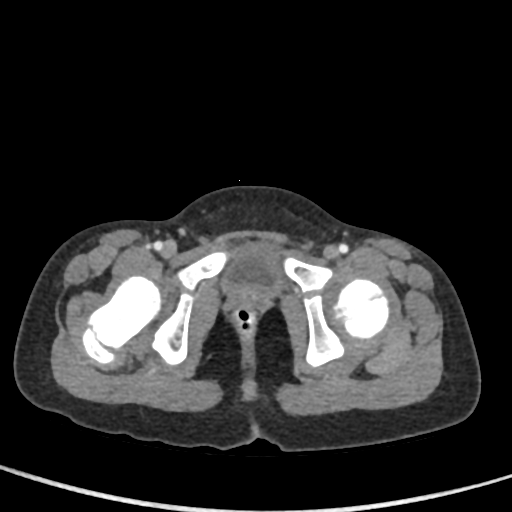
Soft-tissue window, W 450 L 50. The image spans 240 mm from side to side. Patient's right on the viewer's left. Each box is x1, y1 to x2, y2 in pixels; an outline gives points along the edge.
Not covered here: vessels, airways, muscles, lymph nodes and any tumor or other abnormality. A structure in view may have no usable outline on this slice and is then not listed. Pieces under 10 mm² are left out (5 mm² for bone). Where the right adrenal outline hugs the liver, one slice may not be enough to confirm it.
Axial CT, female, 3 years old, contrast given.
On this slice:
Bladder at outline [245, 249, 268, 250, 282, 257, 283, 282, 276, 292, 263, 296, 242, 297, 230, 295, 222, 290, 222, 277, 229, 258, 234, 253]. Rectum at x1=232 y1=306 x2=256 y2=343. Upper right femur: outline [131, 275, 143, 276, 156, 284, 161, 295, 161, 309, 149, 324, 114, 352, 110, 362, 99, 363, 84, 349, 82, 336, 87, 327, 87, 319, 95, 310, 108, 302, 120, 284]. Head of the left femur: outline [357, 279, 366, 279, 373, 282, 386, 296, 388, 309, 387, 323, 380, 333, 369, 339, 344, 330, 335, 320, 335, 305, 343, 287]. Remaining bones: outline [184, 293, 192, 297, 187, 328, 187, 352, 184, 359, 179, 363, 169, 364, 152, 346, 152, 343, 155, 338, 155, 333, 175, 312, 181, 296]; outline [216, 252, 222, 252, 225, 254, 226, 258, 222, 268, 214, 276, 200, 279, 192, 289, 186, 287, 182, 283, 178, 274, 202, 258]; x1=285 y1=258 x2=332 y2=291; outline [317, 295, 321, 297, 322, 313, 325, 323, 337, 336, 344, 351, 337, 358, 331, 359, 318, 366, 313, 366, 306, 360, 310, 332, 304, 300, 310, 299]. Body surface (skin) at outline [232, 186, 271, 186, 288, 190, 340, 220, 388, 234, 424, 252, 451, 282, 471, 331, 481, 376, 479, 396, 471, 412, 458, 423, 440, 431, 381, 447, 343, 453, 288, 453, 262, 442, 233, 449, 182, 449, 138, 441, 92, 431, 31, 403, 16, 381, 14, 348, 32, 289, 56, 250, 69, 238, 91, 226, 114, 220, 166, 218, 205, 194].